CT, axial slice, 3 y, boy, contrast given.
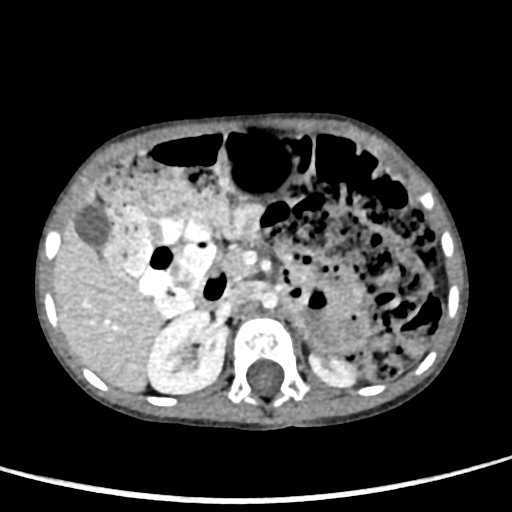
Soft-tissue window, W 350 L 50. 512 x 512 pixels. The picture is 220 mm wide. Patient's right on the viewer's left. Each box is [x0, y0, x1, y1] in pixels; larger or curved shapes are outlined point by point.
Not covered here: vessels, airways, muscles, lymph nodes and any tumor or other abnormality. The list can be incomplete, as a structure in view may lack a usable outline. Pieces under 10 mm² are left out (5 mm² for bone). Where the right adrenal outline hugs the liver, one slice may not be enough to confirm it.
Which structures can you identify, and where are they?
Spinal canal: [248, 362, 280, 390]. The liver is at outline 69,220 78,241 99,258 116,280 143,296 160,319 159,329 147,352 147,384 141,392 121,389 100,377 73,352 61,329 55,305 54,271; [82, 184, 94, 203]. Gallbladder at [73, 203, 109, 249]. Stomach: outline 262,139 273,139 282,143 291,154 293,170 289,182 281,191 271,197 257,199 244,195 234,186 230,177 230,168 234,159 242,150 253,142. Pancreas: outline 237,248 241,250 243,263 246,265 256,265 259,268 259,271 257,273 250,276 241,276 234,273 230,269 226,263 226,257 231,250. The duodenum is at [197, 265, 231, 310]; [278, 265, 306, 302]. Small intestine at outline 214,196 226,196 236,203 256,201 263,204 255,221 255,232 260,247 227,239 217,239 210,227 188,219 180,213 184,208; outline 298,249 339,265 355,282 368,311 367,329 358,345 333,354 320,354 291,324 284,303 299,304 308,292 308,285 305,278 283,262 278,254. The large intestine is at outline 214,130 243,130 255,138 240,149 229,164 228,177 233,192 210,195 177,212 182,218 208,229 215,242 216,255 197,284 195,307 165,323 149,299 116,277 102,258 101,253 110,241 111,226 98,197 97,183 115,163 142,146; outline 305,130 341,134 369,147 404,180 437,232 441,265 433,270 432,277 445,304 443,323 422,357 392,380 364,381 359,376 358,367 339,356 345,350 360,346 370,325 368,304 350,273 338,262 304,248 274,249 258,235 257,223 261,212 290,185 295,173 294,156 281,136. Right kidney at outline 190,311 205,312 209,316 210,328 222,325 227,330 219,374 210,384 193,392 158,391 152,385 148,373 150,350 167,325. Left kidney: [309, 354, 356, 387]. The skeleton is at [45, 295, 56, 325]; [46, 232, 59, 258]; [84, 369, 107, 390]; [148, 397, 175, 406]; outline 257,318 268,318 280,323 289,335 297,374 307,387 300,399 297,400 291,395 279,405 274,404 285,395 281,390 284,370 277,361 261,355 248,366 245,373 245,379 250,388 247,396 254,403 246,401 244,398 235,402 229,397 229,389 236,376 235,339 243,324; [362, 387, 381, 394]; [420, 355, 433, 370]; [442, 233, 453, 255]; [449, 286, 458, 316]. The outer skin contour is at outline 269,111 324,112 365,122 393,139 435,184 457,227 468,277 466,312 449,358 436,377 404,403 365,419 332,426 274,431 191,428 142,421 103,405 85,392 60,364 37,315 34,291 36,251 54,201 85,158 117,134 166,121.